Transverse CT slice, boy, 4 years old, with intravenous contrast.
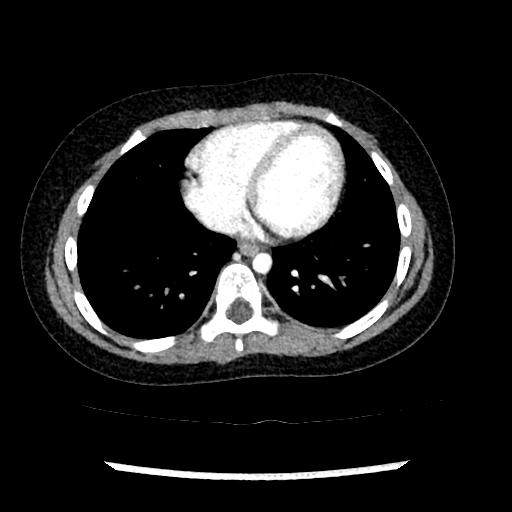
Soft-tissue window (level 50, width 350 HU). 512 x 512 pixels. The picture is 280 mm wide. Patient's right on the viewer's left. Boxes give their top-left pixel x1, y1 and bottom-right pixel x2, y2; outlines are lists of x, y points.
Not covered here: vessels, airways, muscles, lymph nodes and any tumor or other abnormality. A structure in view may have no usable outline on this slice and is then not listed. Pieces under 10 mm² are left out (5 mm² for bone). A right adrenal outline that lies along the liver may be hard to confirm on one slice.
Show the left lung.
Outline [336, 130, 343, 131, 363, 149, 385, 181, 393, 201, 399, 248, 393, 276, 374, 305, 345, 323, 313, 325, 282, 308, 268, 288, 268, 275, 274, 267, 272, 253, 276, 248, 291, 249, 313, 244, 331, 228, 344, 207, 348, 166] with a hole [293, 267, 300, 273, 300, 282, 289, 274] with a hole [319, 271, 332, 278, 337, 292, 316, 278] with a hole [335, 271, 347, 276, 348, 289, 335, 277] with a hole [294, 283, 300, 285, 300, 298, 289, 288].
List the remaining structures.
- Right lung: outline [203, 128, 206, 133, 189, 147, 181, 160, 177, 190, 185, 209, 199, 224, 210, 232, 230, 238, 235, 246, 219, 268, 201, 312, 189, 326, 161, 337, 134, 337, 121, 333, 96, 312, 80, 280, 78, 236, 88, 207, 106, 173, 135, 146, 165, 130]
- Heart: outline [276, 119, 311, 122, 326, 129, 338, 142, 344, 158, 345, 177, 335, 211, 319, 229, 286, 244, 267, 244, 210, 229, 187, 209, 183, 201, 180, 180, 186, 157, 214, 130, 238, 123]
- Vertebral canal: outline [238, 299, 245, 300, 249, 304, 251, 309, 248, 318, 240, 323, 234, 321, 228, 314, 230, 305, 235, 300]
- Esophagus: x1=240 y1=242 x2=258 y2=255
- Bone: x1=65 y1=237 x2=76 y2=269; outline [76, 292, 79, 292, 85, 297, 97, 316, 101, 327, 105, 333, 96, 329, 83, 316, 74, 298, 74, 294]; x1=77 y1=186 x2=93 y2=214; x1=122 y1=130 x2=144 y2=152; outline [167, 337, 172, 337, 173, 343, 169, 347, 156, 352, 143, 352, 134, 346, 138, 342]; outline [233, 265, 246, 267, 254, 277, 261, 295, 260, 315, 276, 325, 276, 332, 271, 335, 259, 330, 244, 333, 225, 331, 217, 334, 210, 341, 206, 341, 202, 337, 202, 327, 213, 319, 217, 310, 216, 296, 219, 281, 225, 269] with a hole [238, 295, 246, 299, 254, 309, 253, 316, 239, 325, 225, 316, 226, 308]; x1=236 y1=339 x2=242 y2=350; x1=326 y1=114 x2=340 y2=125; outline [384, 301, 387, 302, 387, 305, 383, 313, 364, 330, 346, 338, 340, 338, 336, 335, 349, 325, 368, 314]; x1=372 y1=152 x2=392 y2=183; outline [402, 204, 407, 208, 411, 220, 411, 229, 409, 234, 406, 236, 400, 230, 397, 216, 397, 210, 399, 206]; outline [405, 247, 409, 248, 410, 250, 410, 259, 405, 275, 401, 282, 398, 284, 398, 261, 400, 253]
- Body surface (skin): outline [293, 72, 330, 74, 365, 86, 394, 107, 425, 146, 447, 197, 455, 246, 451, 285, 435, 322, 416, 342, 397, 355, 358, 371, 332, 376, 248, 377, 187, 385, 145, 385, 107, 377, 79, 363, 49, 335, 36, 316, 26, 293, 20, 261, 26, 207, 42, 170, 58, 145, 86, 117, 133, 94, 175, 86, 226, 84]